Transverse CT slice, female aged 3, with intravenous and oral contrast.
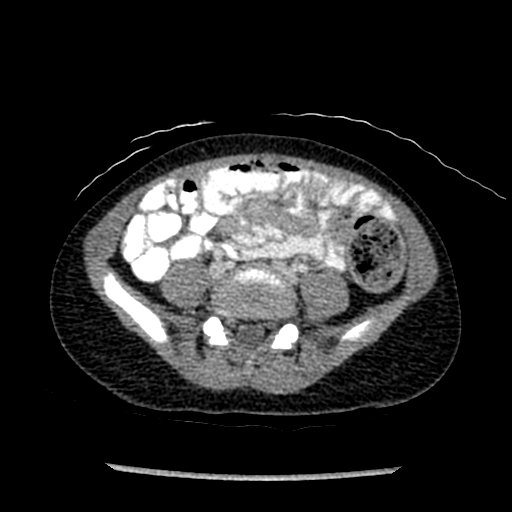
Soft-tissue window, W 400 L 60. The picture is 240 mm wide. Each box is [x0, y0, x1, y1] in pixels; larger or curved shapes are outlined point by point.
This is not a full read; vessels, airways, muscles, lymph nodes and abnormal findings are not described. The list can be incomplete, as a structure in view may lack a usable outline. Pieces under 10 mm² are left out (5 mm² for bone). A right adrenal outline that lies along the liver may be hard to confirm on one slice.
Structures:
Small bowel at outline 254,156 288,160 325,176 364,184 389,203 397,218 394,220 374,211 354,214 349,206 337,207 325,223 324,235 340,248 340,271 325,267 306,254 237,262 220,248 214,248 199,258 173,260 153,282 137,278 120,252 120,241 139,199 165,179. The large bowel is at outline 340,209 349,212 350,220 370,214 392,224 400,232 405,246 404,269 398,282 389,290 383,293 369,293 347,275 344,247 340,241 329,235 327,230 328,222. The bone is at outline 110,274 126,292 156,316 166,336 163,340 156,341 152,339 121,306 108,297 105,292 104,278; outline 211,317 217,318 223,327 223,332 227,340 227,343 224,345 211,344 209,342 209,336 204,332 203,325; outline 286,324 292,324 296,327 298,332 297,338 291,343 291,347 289,348 272,347 275,336; [344, 322, 367, 337]. Body surface (skin) at outline 229,133 289,135 340,148 380,169 423,210 449,256 461,316 455,355 444,374 429,389 396,405 328,415 290,417 165,412 139,407 116,397 69,357 54,329 49,295 56,259 74,225 104,194 156,156 196,138.